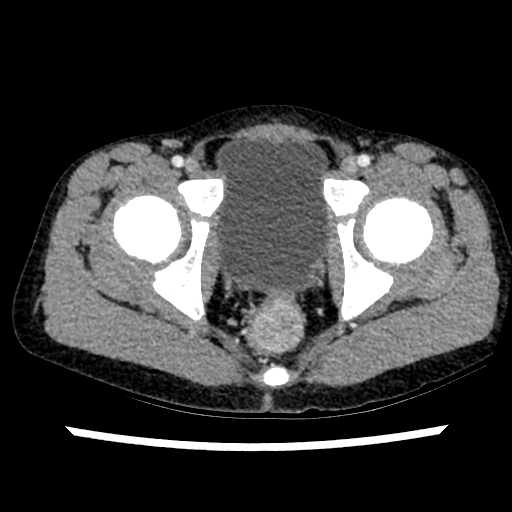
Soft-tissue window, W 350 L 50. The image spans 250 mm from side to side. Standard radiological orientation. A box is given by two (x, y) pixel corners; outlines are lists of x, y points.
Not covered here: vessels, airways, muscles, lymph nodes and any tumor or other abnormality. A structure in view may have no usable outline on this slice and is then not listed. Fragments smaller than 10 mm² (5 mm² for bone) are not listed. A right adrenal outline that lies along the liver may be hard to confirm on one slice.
Pediatric CT, axial slice, male aged 8, contrast-enhanced.
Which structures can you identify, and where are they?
Right femoral head: outline (137, 195) (158, 196) (170, 203) (179, 216) (181, 231) (179, 244) (169, 257) (155, 264) (125, 253) (113, 234) (115, 212)
Urinary bladder: outline (241, 139) (262, 139) (274, 145) (288, 140) (308, 142) (318, 146) (329, 161) (322, 178) (327, 239) (316, 279) (308, 287) (277, 292) (253, 290) (235, 281) (222, 266) (218, 225) (225, 188) (218, 153) (224, 144)
Rectum: outline (284, 293) (294, 298) (301, 314) (303, 320) (301, 341) (296, 347) (283, 353) (261, 353) (252, 349) (248, 345) (248, 332) (263, 299) (269, 294)
Left femoral head: outline (398, 197) (414, 200) (427, 210) (432, 223) (433, 236) (429, 247) (418, 258) (402, 265) (389, 265) (371, 254) (364, 242) (363, 228) (366, 215) (374, 205) (382, 200)
Other bones: outline (193, 219) (197, 222) (207, 222) (209, 225) (200, 264) (200, 290) (203, 313) (195, 320) (161, 296) (153, 287) (156, 279) (154, 274) (172, 262) (181, 259) (190, 248) (192, 237) (191, 221); (178, 179)-(223, 216); (264, 367)-(288, 385); (323, 178)-(368, 215); outline (351, 219) (355, 221) (352, 230) (355, 250) (366, 261) (389, 274) (393, 280) (388, 291) (358, 314) (344, 319) (341, 306) (345, 274) (337, 226) (340, 223) (346, 225)
Skin surface: outline (265, 104) (309, 108) (365, 128) (419, 138) (451, 152) (477, 172) (510, 234) (511, 245) (510, 301) (489, 353) (475, 365) (453, 376) (386, 401) (340, 411) (275, 414) (206, 411) (157, 401) (74, 373) (25, 349) (13, 326) (14, 294) (48, 198) (64, 171) (88, 152) (116, 140) (173, 130) (234, 108)